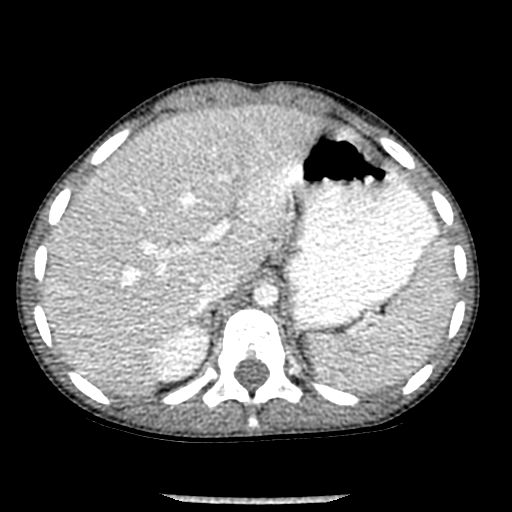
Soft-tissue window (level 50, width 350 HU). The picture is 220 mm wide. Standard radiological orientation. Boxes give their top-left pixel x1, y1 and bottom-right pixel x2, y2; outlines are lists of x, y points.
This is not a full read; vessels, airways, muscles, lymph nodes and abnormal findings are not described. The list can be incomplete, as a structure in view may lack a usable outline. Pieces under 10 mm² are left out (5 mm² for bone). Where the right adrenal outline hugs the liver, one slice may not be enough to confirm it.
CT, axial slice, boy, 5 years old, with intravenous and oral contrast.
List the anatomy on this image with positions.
Liver: outline [248, 103, 282, 106, 327, 118, 313, 134, 299, 163, 293, 187, 291, 234, 273, 256, 254, 268, 233, 291, 216, 298, 155, 343, 148, 359, 148, 375, 159, 385, 156, 395, 133, 398, 113, 393, 77, 373, 63, 356, 50, 330, 44, 303, 44, 282, 52, 232, 87, 178, 140, 130, 178, 112]
Right kidney: outline [189, 324, 199, 325, 207, 333, 208, 346, 202, 361, 191, 373, 181, 379, 160, 379, 152, 370, 152, 354, 155, 347, 164, 337]
Spinal canal: outline [247, 358, 256, 358, 262, 361, 268, 369, 268, 378, 266, 382, 257, 389, 244, 389, 237, 383, 235, 379, 235, 368, 237, 364]
Stomach: outline [325, 126, 354, 130, 401, 168, 431, 210, 439, 235, 421, 254, 407, 284, 383, 303, 335, 325, 298, 331, 292, 324, 288, 308, 284, 274, 301, 215, 296, 199, 300, 166, 308, 147]
Spleen: outline [442, 235, 449, 247, 455, 291, 447, 324, 431, 354, 403, 380, 372, 391, 353, 393, 315, 377, 304, 351, 305, 337, 349, 330, 375, 316, 411, 284, 424, 256]
Skeleton: x1=33 y1=306 x2=50 y2=345; x1=34 y1=246 x2=46 y2=280; x1=49 y1=189 x2=69 y2=224; x1=70 y1=373 x2=108 y2=403; x1=92 y1=130 x2=127 y2=164; outline [209, 367, 213, 369, 217, 376, 214, 378, 210, 378, 194, 394, 177, 404, 170, 404, 164, 400, 171, 393, 203, 376]; outline [245, 309, 266, 313, 276, 324, 284, 352, 283, 374, 301, 391, 298, 401, 271, 397, 264, 402, 256, 402, 256, 391, 268, 379, 270, 371, 264, 362, 252, 355, 240, 360, 233, 371, 234, 378, 247, 391, 246, 400, 224, 399, 212, 407, 203, 400, 203, 396, 220, 377, 218, 358, 223, 349, 218, 345, 223, 341, 226, 323, 231, 316]; x1=317 y1=385 x2=356 y2=405; x1=381 y1=138 x2=414 y2=168; x1=403 y1=365 x2=431 y2=393; x1=432 y1=191 x2=453 y2=224; x1=449 y1=301 x2=464 y2=337; x1=453 y1=246 x2=466 y2=279
Outer skin contour: outline [210, 77, 252, 82, 305, 82, 353, 100, 400, 133, 437, 172, 457, 201, 469, 227, 477, 257, 479, 299, 475, 321, 461, 354, 447, 375, 424, 399, 398, 417, 370, 427, 327, 433, 225, 439, 164, 436, 124, 427, 83, 410, 54, 386, 35, 360, 18, 318, 16, 275, 22, 245, 40, 203, 66, 168, 131, 108, 175, 84]